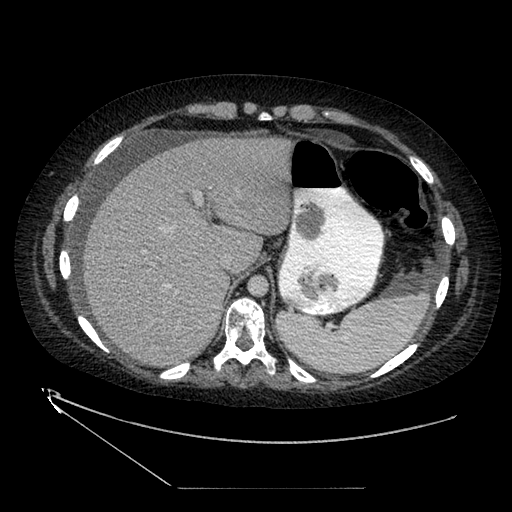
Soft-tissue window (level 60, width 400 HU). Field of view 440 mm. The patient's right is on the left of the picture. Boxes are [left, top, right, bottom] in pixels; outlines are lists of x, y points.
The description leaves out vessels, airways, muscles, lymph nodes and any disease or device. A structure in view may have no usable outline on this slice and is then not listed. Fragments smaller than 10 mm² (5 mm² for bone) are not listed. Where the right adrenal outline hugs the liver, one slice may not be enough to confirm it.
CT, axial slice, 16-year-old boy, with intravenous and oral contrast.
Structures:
[{"structure": "vertebral canal", "location": ["[236, 335, 252, 351]"]},
{"structure": "liver", "location": ["outline 280,135 290,138 288,224 279,233 265,233 257,259 230,275 220,320 208,345 192,359 166,367 148,366 123,353 96,321 83,279 83,253 88,230 106,195 139,163 190,140"], "area": "area 248.9 cm²"},
{"structure": "spleen", "location": ["outline 424,286 430,293 429,304 411,338 388,360 365,371 332,373 311,367 285,347 276,331 275,317 279,310 312,316 325,330 333,332 353,310 378,299 411,296"], "area": "area 57.2 cm²"},
{"structure": "stomach", "location": ["outline 304,138 321,142 331,151 348,192 378,220 384,234 381,259 371,291 337,313 320,314 292,307 283,300 278,285 279,263 293,224 293,149 295,143"], "area": "area 93.7 cm²"},
{"structure": "large bowel", "location": ["outline 360,148 392,154 404,161 422,179 427,189 431,214 429,223 423,230 413,233 404,231 393,219 372,210 356,196 346,178 345,163 349,154"], "area": "area 35.8 cm²"},
{"structure": "bone", "location": ["[59, 251, 70, 278]", "[63, 195, 79, 220]", "outline 79,316 85,318 90,323 98,335 100,341 108,349 108,351 105,351 97,345 83,330 78,322", "outline 120,136 122,137 119,144 101,161 98,163 94,163 94,159 100,150 111,140", "[160, 363, 189, 379]", "outline 242,298 254,301 263,312 263,344 267,353 275,359 274,363 277,368 275,374 271,376 267,376 262,372 263,362 258,358 252,358 248,363 243,364 236,358 231,357 221,365 218,371 214,366 214,358 223,349 226,342 226,311 231,304 with a hole 243,331 247,331 254,341 253,347 247,351 242,351 236,345 236,340", "[260, 112, 271, 119]", "outline 289,360 292,360 312,376 315,380 306,383 301,382 297,379 289,370", "outline 412,344 416,344 416,348 409,357 389,371 375,377 371,376 388,360", "outline 411,157 418,159 425,165 433,177 432,182 428,182 417,171 410,161", "[435, 276, 448, 307]", "[441, 217, 455, 244]"]},
{"structure": "body surface (skin)", "location": ["outline 212,74 294,76 365,92 413,113 453,149 489,205 501,247 501,281 493,320 483,345 467,365 439,383 404,397 335,409 284,411 265,407 227,407 135,393 65,365 40,344 20,302 14,272 14,240 20,211 43,167 76,126 108,102 147,86"]}]